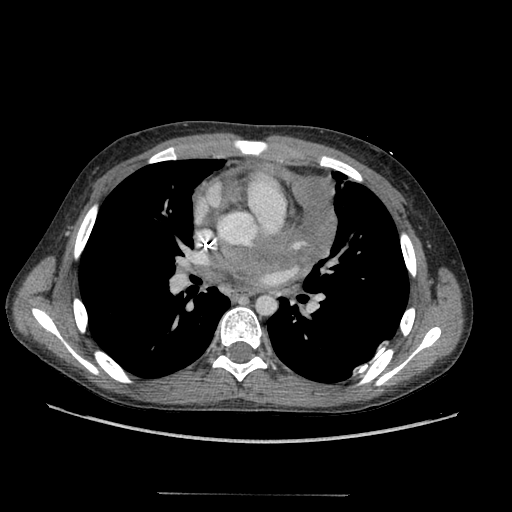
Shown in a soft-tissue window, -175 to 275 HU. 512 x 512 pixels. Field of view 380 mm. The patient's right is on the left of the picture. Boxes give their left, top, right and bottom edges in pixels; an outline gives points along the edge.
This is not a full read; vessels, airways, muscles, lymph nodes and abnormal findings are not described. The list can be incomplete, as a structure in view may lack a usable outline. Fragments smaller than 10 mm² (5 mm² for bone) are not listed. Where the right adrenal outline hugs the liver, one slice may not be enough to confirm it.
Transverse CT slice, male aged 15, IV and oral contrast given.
Outlined structures:
Vertebral canal: left=228, top=340, right=252, bottom=361
Right lung: outline (178, 160) (221, 160) (223, 164) (206, 175) (191, 192) (192, 244) (187, 245) (172, 233) (181, 252) (173, 257) (175, 268) (167, 279) (167, 288) (173, 296) (182, 294) (184, 298) (191, 286) (197, 287) (198, 294) (206, 294) (210, 288) (215, 288) (227, 298) (229, 306) (221, 314) (209, 343) (196, 359) (165, 375) (143, 377) (125, 369) (94, 338) (80, 292) (80, 263) (98, 213) (110, 193) (145, 166) with a hole (167, 197) (172, 212) (166, 221) (159, 212) with a hole (190, 297) (194, 299) (194, 309) (188, 313) (183, 306) with a hole (178, 312) (180, 314) (178, 326) (168, 334) (171, 323)
Left lung: outline (347, 182) (360, 184) (372, 192) (391, 217) (409, 291) (395, 332) (388, 339) (383, 339) (368, 359) (356, 365) (351, 374) (340, 381) (316, 381) (297, 373) (276, 354) (268, 322) (283, 298) (296, 308) (299, 315) (310, 321) (326, 298) (322, 291) (307, 291) (304, 281) (316, 266) (320, 276) (326, 274) (329, 277) (335, 271) (332, 267) (340, 262) (340, 256) (350, 246) (350, 240) (357, 231) (355, 229) (339, 251) (331, 256) (338, 231) (334, 200); left=333, top=173, right=342, bottom=179
Heart: outline (251, 161) (270, 161) (301, 172) (310, 182) (317, 201) (319, 225) (313, 253) (297, 273) (280, 281) (256, 283) (226, 275) (207, 261) (196, 241) (193, 208) (201, 187) (220, 172)
Esophagus: left=232, top=286, right=257, bottom=299
Bone: outline (33, 308) (41, 310) (51, 319) (61, 338) (81, 358) (93, 365) (96, 368) (97, 373) (93, 373) (83, 365) (73, 356) (65, 344) (54, 333) (47, 330) (40, 324) (32, 313); left=73, top=299, right=87, bottom=331; outline (94, 206) (96, 208) (96, 213) (93, 225) (81, 251) (76, 257) (74, 255) (74, 247) (78, 231) (85, 216); outline (96, 352) (101, 352) (114, 361) (120, 367) (129, 381) (120, 381) (113, 378) (107, 373) (98, 363) (95, 356); outline (168, 148) (173, 148) (173, 152) (175, 155) (174, 159) (170, 158) (150, 162) (150, 159) (154, 155); outline (221, 355) (225, 356) (232, 362) (238, 364) (247, 363) (252, 358) (257, 356) (266, 364) (266, 367) (256, 368) (248, 372) (241, 380) (238, 380) (231, 372) (223, 367) (213, 366) (213, 363); left=220, top=307, right=261, bottom=348; left=236, top=141, right=266, bottom=154; outline (324, 156) (327, 158) (337, 160) (352, 167) (361, 176) (361, 179) (357, 180) (338, 169) (321, 165) (320, 162); outline (387, 350) (392, 351) (391, 358) (387, 365) (374, 378) (367, 382) (361, 383) (360, 382) (375, 361) (374, 358) (376, 354) (378, 352) (384, 352); left=365, top=365, right=367, bottom=369; outline (433, 327) (438, 327) (440, 329) (439, 337) (430, 346) (425, 347) (417, 352) (401, 369) (390, 378) (383, 383) (377, 385) (376, 382) (384, 374) (403, 363) (412, 354) (422, 342) (424, 336); left=400, top=308, right=414, bottom=335; left=401, top=235, right=416, bottom=275
Body surface (skin): outline (197, 120) (333, 130) (382, 149) (408, 171) (451, 235) (471, 292) (471, 328) (459, 356) (446, 373) (396, 401) (354, 413) (172, 413) (136, 409) (108, 401) (46, 365) (17, 339) (8, 318) (8, 292) (82, 170) (107, 146) (128, 134)